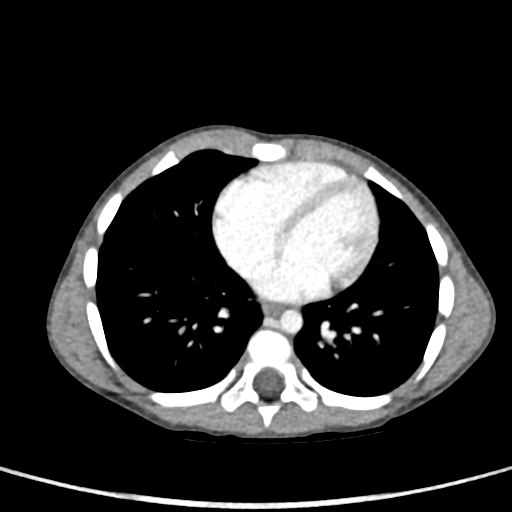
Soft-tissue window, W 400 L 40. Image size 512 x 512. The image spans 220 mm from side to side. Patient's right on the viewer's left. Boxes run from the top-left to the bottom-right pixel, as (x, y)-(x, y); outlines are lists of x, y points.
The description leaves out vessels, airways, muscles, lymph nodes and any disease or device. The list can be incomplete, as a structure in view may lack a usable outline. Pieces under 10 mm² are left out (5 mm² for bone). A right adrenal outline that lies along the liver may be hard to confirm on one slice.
Axial CT, 3 y, female, contrast given.
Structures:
Spinal canal at (252, 366)-(285, 397). The right lung is at outline (207, 150) (253, 161) (252, 165) (231, 175) (219, 188) (209, 216) (209, 231) (223, 264) (248, 290) (244, 301) (256, 306) (261, 319) (248, 335) (235, 362) (221, 378) (197, 389) (162, 391) (133, 377) (110, 350) (98, 305) (98, 259) (106, 233) (122, 203) (145, 182) (177, 166) (189, 156) with a hole (201, 197) (204, 202) (196, 219) (191, 206) (195, 199) with a hole (154, 284) (160, 293) (156, 298) (124, 301) (138, 291) (152, 291) with a hole (222, 304) (232, 309) (232, 317) (226, 322) (224, 333) (217, 338) (201, 327) (213, 320) with a hole (156, 309) (163, 317) (187, 315) (191, 321) (200, 322) (196, 337) (203, 343) (204, 353) (196, 344) (185, 353) (182, 349) (178, 366) (169, 374) (177, 343) (177, 325) (162, 322) (143, 326) (140, 321). Left lung: outline (375, 185) (397, 199) (423, 229) (437, 269) (437, 306) (431, 332) (415, 368) (386, 391) (374, 395) (353, 395) (322, 384) (300, 358) (295, 342) (306, 326) (304, 311) (307, 306) (326, 302) (329, 309) (332, 306) (330, 301) (344, 295) (370, 268) (382, 241) (384, 225) (384, 213) (373, 188) with a hole (382, 257) (388, 261) (394, 259) (396, 264) (383, 268) (378, 265) with a hole (350, 301) (358, 301) (362, 311) (343, 314) (341, 309) with a hole (379, 307) (385, 307) (386, 314) (371, 318) (368, 314) with a hole (327, 317) (341, 331) (355, 323) (360, 324) (365, 332) (361, 338) (353, 338) (353, 347) (337, 340) (341, 348) (339, 364) (329, 356) (329, 348) (321, 350) (313, 342) (319, 336) (317, 325) with a hole (375, 330) (380, 333) (384, 351) (376, 348) (369, 337) (369, 332). The heart is at outline (296, 159) (336, 164) (363, 179) (375, 203) (378, 234) (363, 271) (344, 289) (324, 299) (285, 303) (259, 297) (228, 264) (214, 239) (212, 217) (221, 191) (234, 178) (260, 164). Esophagus: (262, 301)-(286, 319). The bones are at (84, 250)-(97, 284); (87, 305)-(107, 354); (98, 196)-(120, 229); outline (262, 331) (274, 332) (286, 340) (289, 346) (288, 361) (300, 376) (307, 374) (322, 387) (339, 394) (361, 398) (383, 396) (386, 401) (371, 409) (351, 409) (319, 400) (312, 409) (307, 410) (282, 397) (284, 376) (271, 366) (261, 368) (253, 378) (255, 400) (244, 402) (234, 409) (224, 407) (219, 397) (194, 405) (164, 405) (155, 399) (158, 394) (197, 391) (225, 380) (228, 380) (227, 387) (232, 387) (251, 359) (249, 346) (252, 339); (156, 154)-(175, 171); (254, 144)-(283, 160); (260, 406)-(275, 421); (367, 170)-(395, 192); (424, 327)-(444, 369); (428, 227)-(447, 262); (438, 279)-(453, 313). The skin surface is at outline (206, 126) (237, 126) (280, 135) (325, 136) (356, 146) (396, 170) (445, 219) (487, 287) (495, 321) (481, 354) (446, 389) (386, 423) (363, 431) (291, 439) (244, 439) (168, 429) (81, 383) (58, 360) (46, 325) (50, 298) (74, 240) (94, 205) (129, 166) (166, 140).